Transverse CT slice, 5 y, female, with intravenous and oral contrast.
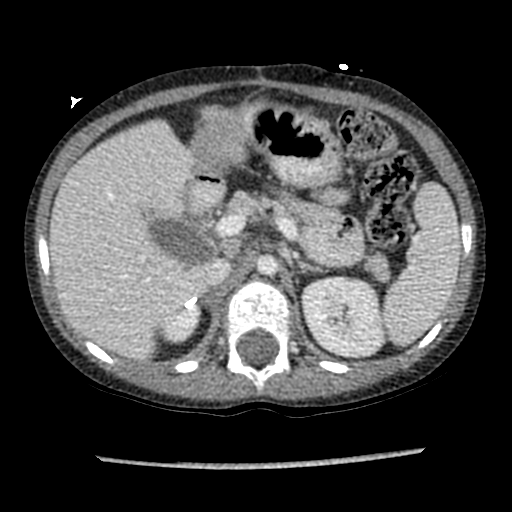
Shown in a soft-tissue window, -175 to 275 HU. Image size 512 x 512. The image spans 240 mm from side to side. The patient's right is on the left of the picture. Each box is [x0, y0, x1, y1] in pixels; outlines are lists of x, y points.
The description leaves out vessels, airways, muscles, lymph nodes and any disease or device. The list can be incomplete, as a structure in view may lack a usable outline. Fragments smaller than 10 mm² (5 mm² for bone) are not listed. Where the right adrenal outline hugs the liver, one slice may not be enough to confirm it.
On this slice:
| Label | Position |
|---|---|
| Liver | outline 156,119 173,129 190,151 192,162 185,185 181,219 155,219 147,227 149,237 157,248 175,260 198,264 225,260 229,270 225,279 208,287 197,300 168,312 161,320 149,357 141,358 106,349 74,323 58,294 48,236 52,204 71,163 116,134; area 56.7 cm² |
| Gallbladder | outline 165,220 183,220 199,229 211,242 214,250 213,255 204,261 187,262 175,259 166,253 154,243 149,232 149,226 151,224; area 4.5 cm² |
| Right kidney | outline 186,306 196,306 198,309 198,317 195,328 191,335 186,339 178,342 171,341 167,339 162,333 163,322 169,315; area 2.2 cm² |
| Duodenum | outline 214,117 226,120 239,132 245,141 247,154 245,159 231,170 220,199 207,207 197,209 190,204 189,200 195,169 193,133 200,123; area 7.9 cm² |
| Small bowel | outline 335,188 347,192 347,206 364,224 365,248 354,261 344,264 315,263 305,257 282,231 223,235 216,228 216,219 223,203 229,196 239,192 277,203 301,226 327,228 337,220 337,212 326,203 308,198 316,191; area 13.2 cm² |
| Vertebral canal | outline 256,331 265,332 269,334 275,345 273,355 268,360 260,363 255,363 247,360 242,352 242,340 247,335 |
| Stomach | outline 266,101 293,105 330,129 341,154 341,170 336,180 314,189 295,190 278,179 253,144 245,124 248,107; area 13.6 cm² |
| Pancreas | outline 279,190 282,190 303,202 317,202 325,205 333,209 337,213 337,215 327,225 320,227 309,225 299,217 291,213 282,204 277,196; outline 379,250 384,254 389,264 391,281 387,283 381,282 370,275 367,271 365,264 365,258 368,255; area 3.8 cm² |
| Left kidney | outline 340,276 359,278 375,289 386,339 373,355 350,357 328,350 315,338 303,317 303,289 314,281; area 12.1 cm² |
| Large bowel | outline 358,108 371,110 392,126 400,146 411,156 418,171 407,204 411,229 401,246 394,250 382,249 368,239 366,221 370,202 362,190 361,169 350,159 338,137 336,122 340,112; area 15.2 cm² |
| Spleen | outline 427,180 442,185 453,202 459,226 459,270 436,319 411,342 400,345 386,331 381,307 388,289 404,268 408,243 418,229 413,202; area 17.3 cm² |
| Bone | [39, 238, 49, 273]; [86, 342, 113, 363]; [176, 360, 197, 372]; outline 253,282 266,284 276,289 283,296 288,310 284,319 287,322 285,324 286,356 289,367 287,370 276,372 266,378 260,388 254,383 257,377 253,373 251,379 242,373 231,371 228,367 231,345 229,304 239,290 with a hole 257,326 269,330 280,343 275,363 259,372 241,363 233,345 242,333; [320, 361, 347, 373]; [419, 324, 440, 347]; [462, 225, 471, 252] |
| Body surface (skin) | outline 290,63 355,74 394,88 420,107 461,155 477,187 485,221 483,288 466,334 438,368 417,382 384,395 338,406 292,408 258,403 188,411 149,403 90,379 55,346 38,317 28,286 24,258 25,217 34,183 46,159 86,112 117,92 148,78 203,66 |